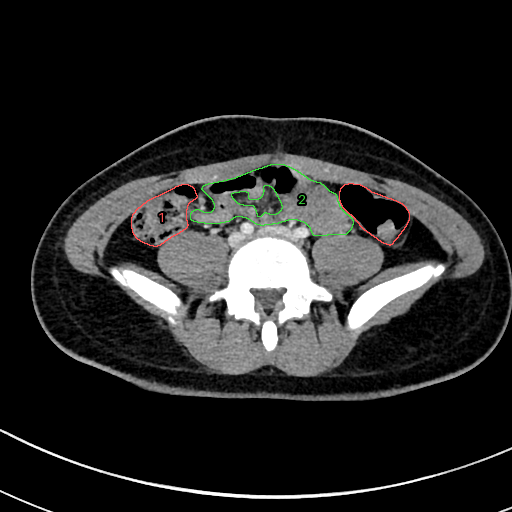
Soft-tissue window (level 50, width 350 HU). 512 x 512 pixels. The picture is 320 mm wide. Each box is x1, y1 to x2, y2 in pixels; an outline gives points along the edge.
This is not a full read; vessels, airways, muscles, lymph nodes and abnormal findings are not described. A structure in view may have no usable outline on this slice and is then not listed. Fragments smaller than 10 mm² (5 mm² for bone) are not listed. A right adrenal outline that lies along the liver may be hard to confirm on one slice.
Axial CT, 12 y, female, contrast given.
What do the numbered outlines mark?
1: large intestine
2: small intestine
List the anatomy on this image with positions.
| Structure | Location |
|---|---|
| Large intestine | outline [181, 184, 192, 186, 197, 195, 187, 206, 187, 227, 157, 246, 149, 245, 137, 239, 131, 228, 131, 217, 135, 210, 147, 200]; outline [348, 183, 360, 184, 372, 192, 396, 200, 406, 207, 409, 212, 409, 220, 392, 244, 383, 243, 364, 230, 342, 207, 339, 200, 339, 191, 344, 184] |
| Small intestine | outline [270, 164, 289, 166, 335, 193, 339, 205, 353, 220, 351, 229, 346, 234, 313, 235, 304, 222, 296, 219, 264, 225, 241, 216, 220, 223, 190, 219, 191, 211, 199, 209, 210, 212, 214, 207, 212, 200, 201, 189, 203, 185, 234, 178] with a hole [265, 185, 274, 190, 281, 203, 281, 209, 275, 214, 264, 212, 258, 216, 253, 205, 240, 204, 231, 195, 245, 191, 249, 199, 258, 199] |
| Skeleton | outline [114, 270, 117, 270, 121, 274, 125, 270, 135, 272, 170, 290, 179, 301, 179, 304, 175, 307, 175, 313, 168, 312, 158, 307, 143, 298, 128, 285, 124, 285, 121, 283, 112, 273]; outline [265, 237, 280, 239, 296, 247, 305, 258, 310, 281, 322, 287, 331, 298, 313, 298, 307, 313, 280, 322, 279, 313, 285, 307, 283, 295, 287, 289, 251, 287, 249, 291, 254, 297, 258, 323, 230, 314, 222, 296, 211, 300, 211, 296, 228, 286, 229, 266, 237, 251, 249, 242]; x1=262 y1=321 x2=277 y2=350; outline [440, 265, 443, 267, 443, 270, 438, 275, 435, 276, 433, 274, 420, 286, 408, 290, 390, 300, 358, 327, 350, 327, 348, 320, 350, 311, 359, 297, 365, 292, 379, 284, 420, 268, 426, 266, 436, 268] |
| Outer skin contour | outline [227, 114, 270, 118, 316, 117, 359, 126, 402, 148, 467, 195, 488, 218, 510, 255, 510, 324, 490, 353, 456, 377, 402, 395, 365, 402, 321, 402, 155, 394, 132, 387, 83, 363, 56, 345, 38, 320, 30, 287, 36, 248, 55, 212, 83, 183, 147, 142, 184, 124] |